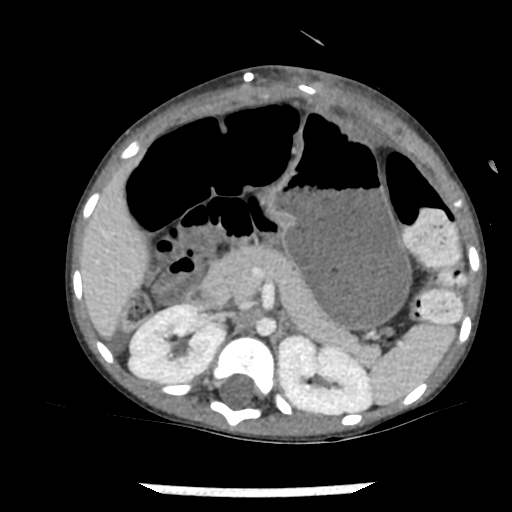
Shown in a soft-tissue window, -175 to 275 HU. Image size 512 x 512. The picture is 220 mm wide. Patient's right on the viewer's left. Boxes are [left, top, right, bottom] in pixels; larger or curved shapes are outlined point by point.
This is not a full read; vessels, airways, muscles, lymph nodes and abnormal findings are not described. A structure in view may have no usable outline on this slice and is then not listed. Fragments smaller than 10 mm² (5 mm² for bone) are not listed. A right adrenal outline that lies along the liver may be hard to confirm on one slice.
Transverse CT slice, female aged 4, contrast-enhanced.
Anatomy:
[{"structure": "liver", "location": ["outline 126,164 128,169 121,181 123,207 135,230 150,243 151,262 143,280 128,295 113,333 104,337 95,329 86,307 81,253 88,224 102,194 116,172"]},
{"structure": "large intestine", "location": ["outline 136,287 140,288 147,295 153,306 153,312 130,333 127,333 122,328 121,315 128,298", "outline 268,100 287,100 305,111 299,128 297,157 289,171 272,186 250,190 240,197 212,195 190,207 155,235 143,235 128,215 123,185 127,173 150,141 167,128 194,116", "outline 389,149 405,152 425,170 459,220 466,255 467,291 463,315 456,323 410,319 410,302 426,275 406,248 388,201 383,159"]},
{"structure": "right kidney", "location": ["outline 182,303 195,306 200,314 214,314 225,326 225,337 211,362 190,382 161,384 136,376 127,367 131,354 130,339 155,314"]},
{"structure": "small intestine", "location": ["outline 256,191 267,195 269,213 283,220 278,244 252,244 217,255 207,262 201,281 191,286 181,301 158,307 145,288 146,277 154,263 154,243 158,235 192,208 214,196 243,198"]},
{"structure": "duodenum", "location": ["[184, 284, 221, 311]"]},
{"structure": "pancreas", "location": ["outline 251,246 282,253 294,267 314,305 326,318 356,336 359,344 378,345 380,354 371,366 365,367 346,350 316,341 304,332 286,314 278,286 259,266 251,269 261,280 250,297 223,303 213,300 203,286 209,270 229,254"]},
{"structure": "spinal canal", "location": ["outline 237,374 242,374 250,378 255,386 258,398 253,405 242,409 234,410 223,403 218,395 218,389 225,380"]},
{"structure": "stomach", "location": ["outline 313,108 329,111 360,130 369,140 383,193 407,256 410,272 407,293 396,311 373,327 343,327 322,312 284,248 282,230 286,220 274,216 270,209 269,199 273,190 298,160 302,126"]},
{"structure": "left kidney", "location": ["outline 296,334 307,337 318,350 323,346 334,346 357,361 369,379 371,405 359,412 344,411 340,414 306,411 293,406 278,384 278,348 285,338"]},
{"structure": "spleen", "location": ["outline 421,323 453,326 456,331 451,344 434,370 411,391 386,405 375,404 369,375 371,367 380,357 387,354 412,326"]},
{"structure": "skeleton", "location": ["[73, 271, 82, 298]", "[83, 194, 98, 217]", "[97, 342, 112, 362]", "[122, 142, 138, 158]", "[163, 384, 189, 395]", "outline 215,401 221,402 234,411 246,408 258,410 259,415 256,418 243,419 235,425 231,425 221,413 213,410 210,407 212,402", "outline 240,338 251,338 261,342 268,349 272,357 273,383 266,393 262,392 254,380 247,374 237,372 222,378 218,378 214,374 214,370 218,365 219,356 223,349 234,340", "[276, 395, 291, 414]", "[342, 414, 361, 425]", "[403, 383, 426, 404]", "[455, 201, 460, 206]", "[459, 317, 470, 341]", "[469, 247, 479, 270]"]},
{"structure": "outer skin contour", "location": ["outline 264,65 303,67 343,76 379,91 398,104 428,132 444,153 471,202 481,229 486,258 485,290 475,335 463,362 446,386 426,404 357,437 316,443 268,443 235,439 167,421 134,403 104,378 82,349 70,320 65,286 69,231 80,198 109,149 138,120 171,98 224,74"]}]